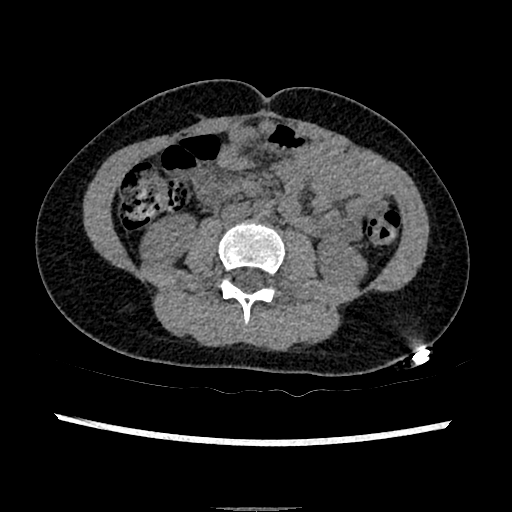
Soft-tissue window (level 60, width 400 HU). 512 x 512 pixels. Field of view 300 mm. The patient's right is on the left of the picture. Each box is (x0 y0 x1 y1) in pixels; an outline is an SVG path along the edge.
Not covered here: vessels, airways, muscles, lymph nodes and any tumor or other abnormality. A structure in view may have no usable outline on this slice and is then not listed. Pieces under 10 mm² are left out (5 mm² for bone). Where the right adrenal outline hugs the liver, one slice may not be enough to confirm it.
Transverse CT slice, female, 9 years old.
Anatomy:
[{"structure": "large intestine", "location": ["outline M142 161L151 162L163 178L182 179L188 187L189 200L180 210L161 211L148 225L127 231L122 227L118 218V207L121 201L119 183L126 170Z", "(360 208 401 245)"]},
{"structure": "right kidney", "location": ["(140 213 196 265)"]},
{"structure": "small intestine", "location": ["outline M263 120H274L288 126L306 140L337 146L375 168L391 193L383 209L375 213L364 211L359 216V239L349 240L335 235L316 237L288 223L277 209V201L284 192L279 179L256 195L234 194L220 203L207 205L195 196L185 178L169 175L161 167V151L174 141L191 135L214 133L224 142L233 128L252 126Z"]},
{"structure": "left kidney", "location": ["(317 237 366 284)"]},
{"structure": "bones", "location": ["(218 224 284 273)", "outline M224 280H227L245 294H253L262 289H272V298L268 302L262 299L254 300L249 308V318L246 322L243 315V308L240 302L234 297H223L221 284Z"]},
{"structure": "skin surface", "location": ["outline M216 79L236 80L267 93L304 86L341 94L389 120L418 148L457 209L469 253L463 299L432 348L422 345L403 363L399 360L391 369L342 377L231 367H186L145 361L114 351L87 336L59 310L42 281L35 249L40 208L56 177L86 144L137 104L177 86Z"]}]